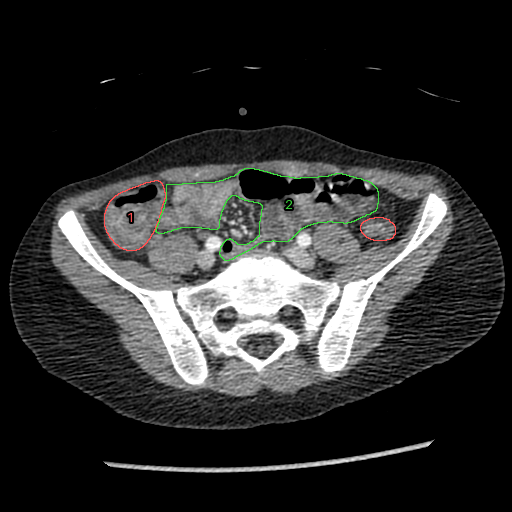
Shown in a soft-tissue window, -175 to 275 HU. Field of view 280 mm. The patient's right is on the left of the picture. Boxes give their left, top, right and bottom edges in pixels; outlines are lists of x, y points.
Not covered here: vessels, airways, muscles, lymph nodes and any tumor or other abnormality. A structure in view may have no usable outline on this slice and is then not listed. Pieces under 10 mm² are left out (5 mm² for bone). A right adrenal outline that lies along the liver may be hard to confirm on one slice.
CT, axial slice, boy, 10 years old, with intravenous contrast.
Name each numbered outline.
1: large bowel
2: small bowel
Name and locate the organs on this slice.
Small bowel: outline (244, 168) (295, 178) (335, 173) (361, 178) (377, 188) (377, 208) (347, 223) (328, 221) (308, 225) (288, 241) (263, 241) (229, 260) (224, 260) (219, 254) (226, 239) (246, 244) (259, 235) (262, 208) (259, 203) (232, 195) (223, 207) (217, 229) (181, 227) (164, 233) (155, 231) (166, 199) (166, 184) (214, 182) (233, 176); area 31.6 cm²
Large bowel: outline (154, 180) (162, 183) (165, 192) (155, 229) (147, 242) (139, 249) (123, 249) (115, 244) (106, 232) (104, 226) (106, 207) (118, 193); outline (374, 217) (383, 217) (389, 219) (394, 224) (395, 234) (392, 238) (386, 240) (373, 240) (366, 237) (361, 232) (361, 223) (369, 218); area 11.5 cm²
Bone: outline (68, 211) (74, 212) (96, 253) (115, 273) (139, 288) (171, 291) (180, 317) (194, 335) (203, 354) (207, 373) (202, 382) (189, 383) (178, 373) (160, 333) (138, 297) (97, 270) (73, 247) (58, 225) (60, 218); outline (268, 256) (278, 258) (310, 279) (327, 285) (334, 282) (339, 291) (326, 306) (323, 318) (312, 335) (305, 330) (304, 314) (295, 305) (283, 305) (269, 318) (270, 324) (280, 323) (297, 334) (299, 340) (293, 349) (283, 351) (270, 362) (266, 363) (266, 360) (283, 343) (284, 337) (280, 332) (248, 332) (239, 336) (237, 345) (262, 363) (258, 368) (236, 354) (214, 352) (211, 349) (215, 345) (213, 341) (200, 337) (191, 316) (178, 303) (177, 291) (207, 283) (240, 258) with a hole (228, 305) (253, 319) (220, 333) (211, 319) (218, 309); outline (431, 193) (445, 204) (446, 213) (434, 230) (377, 282) (362, 312) (346, 362) (341, 369) (327, 372) (320, 366) (318, 343) (324, 328) (339, 307) (344, 286) (350, 282) (366, 280) (405, 249) (419, 225)
Body surface (skin): outline (271, 126) (305, 128) (363, 150) (425, 162) (449, 174) (483, 215) (501, 252) (505, 291) (498, 316) (489, 330) (448, 360) (367, 398) (313, 418) (243, 429) (195, 430) (136, 421) (118, 414) (48, 372) (18, 333) (9, 296) (14, 256) (45, 201) (68, 184) (111, 170) (182, 136) (219, 128)